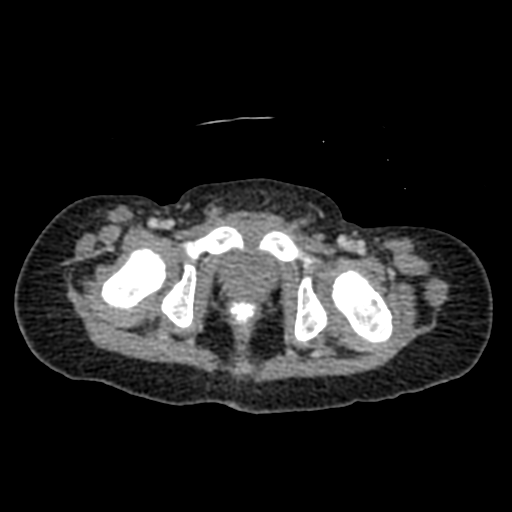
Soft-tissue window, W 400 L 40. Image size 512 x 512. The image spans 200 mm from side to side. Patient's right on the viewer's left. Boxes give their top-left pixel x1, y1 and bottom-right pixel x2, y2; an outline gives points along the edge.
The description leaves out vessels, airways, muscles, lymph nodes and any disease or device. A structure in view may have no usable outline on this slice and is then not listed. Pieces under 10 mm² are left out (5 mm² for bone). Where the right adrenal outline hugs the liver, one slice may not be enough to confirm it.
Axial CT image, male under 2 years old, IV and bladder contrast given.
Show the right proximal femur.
Outline [144, 247, 155, 252, 165, 263, 166, 277, 163, 285, 130, 307, 117, 307, 109, 304, 102, 297, 103, 283, 127, 262, 134, 250]; 3.9 cm².
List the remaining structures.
Urinary bladder: x1=218 y1=248 x2=278 y2=296; 3.6 cm²
Rectum: x1=220 y1=296 x2=263 y2=351; 2.3 cm²
Left proximal femur: outline [345, 270, 352, 270, 362, 276, 384, 300, 391, 314, 393, 326, 387, 339, 370, 341, 359, 335, 334, 303, 332, 286, 336, 277]; 4.3 cm²
Other bones: x1=161 y1=264 x2=195 y2=327; outline [222, 226, 233, 228, 241, 236, 243, 242, 243, 246, 241, 248, 234, 246, 218, 254, 213, 254, 207, 250, 204, 250, 200, 252, 195, 258, 191, 257, 188, 254, 186, 250, 186, 244, 189, 242, 193, 243, 203, 238, 216, 228]; x1=260 y1=231 x2=298 y2=261; x1=294 y1=278 x2=326 y2=341
Skin surface: outline [242, 179, 269, 179, 307, 187, 325, 195, 348, 218, 362, 225, 423, 227, 444, 232, 467, 245, 484, 268, 492, 300, 490, 331, 478, 359, 455, 378, 407, 394, 333, 408, 264, 413, 220, 404, 171, 404, 145, 399, 106, 384, 69, 377, 50, 368, 33, 353, 19, 327, 15, 292, 29, 250, 58, 213, 90, 197, 131, 195, 168, 201, 202, 185]